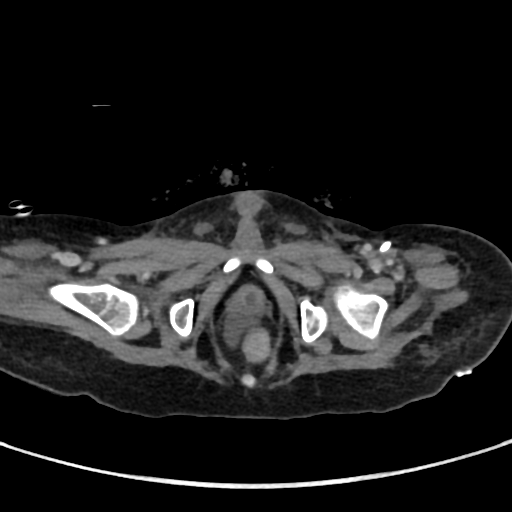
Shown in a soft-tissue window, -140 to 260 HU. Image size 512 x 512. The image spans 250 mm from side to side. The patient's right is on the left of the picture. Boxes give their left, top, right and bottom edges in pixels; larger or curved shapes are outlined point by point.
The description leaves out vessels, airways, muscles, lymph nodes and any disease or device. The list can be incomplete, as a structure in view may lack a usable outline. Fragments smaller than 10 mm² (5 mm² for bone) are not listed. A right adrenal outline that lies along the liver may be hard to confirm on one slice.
Axial CT image, boy aged 2, contrast given.
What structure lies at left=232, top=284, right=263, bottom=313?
Urinary bladder.
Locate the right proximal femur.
Outline (66, 284) (86, 287) (107, 284) (134, 296) (137, 300) (137, 311) (133, 323) (119, 335) (111, 333) (98, 322) (53, 296) (49, 291) (52, 286); about 6.5 cm² on this slice.
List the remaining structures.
Rectum: left=242, top=327, right=270, bottom=364; about 2.1 cm² on this slice
Left proximal femur: left=333, top=286, right=387, bottom=338; about 4.2 cm² on this slice
Other bones: left=170, top=299, right=193, bottom=336; left=224, top=258, right=239, bottom=271; left=242, top=376, right=254, bottom=385; left=257, top=259, right=272, bottom=273; left=300, top=300, right=326, bottom=342
Outer skin contour: outline (244, 190) (284, 192) (326, 216) (376, 231) (398, 224) (441, 224) (488, 240) (510, 254) (510, 332) (477, 366) (456, 371) (451, 381) (436, 393) (385, 413) (326, 414) (287, 421) (220, 419) (213, 416) (144, 417) (111, 409) (82, 397) (55, 395) (1, 375) (1, 212) (11, 217) (41, 212) (75, 214) (133, 225) (167, 216) (206, 198)